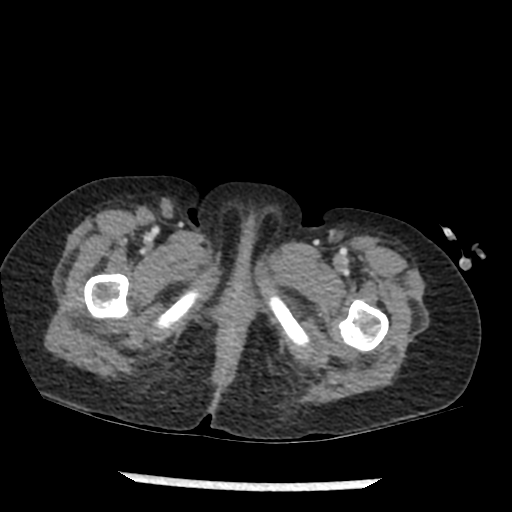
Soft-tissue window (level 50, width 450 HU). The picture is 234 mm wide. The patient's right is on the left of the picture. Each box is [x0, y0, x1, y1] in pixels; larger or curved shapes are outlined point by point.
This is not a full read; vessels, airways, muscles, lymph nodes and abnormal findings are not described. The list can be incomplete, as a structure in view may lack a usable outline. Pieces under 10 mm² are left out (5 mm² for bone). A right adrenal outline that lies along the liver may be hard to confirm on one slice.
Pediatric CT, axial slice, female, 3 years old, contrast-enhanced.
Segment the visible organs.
| Organ or tissue | Where |
|---|---|
| Right proximal femur | [84, 274, 128, 317] |
| Left proximal femur | [339, 300, 388, 350] |
| Other bones | outline 190,292 194,292 197,295 187,310 167,327 161,327 158,324 160,317 182,297; outline 273,297 278,298 283,303 307,336 308,340 304,344 302,345 296,343 286,333 270,305 271,298 |
| Skin surface | outline 120,176 170,176 204,188 234,181 260,182 286,192 310,218 341,208 353,208 383,214 415,228 461,261 466,270 480,322 479,351 467,385 449,406 427,417 354,435 321,435 283,443 251,441 210,427 170,432 133,426 83,413 51,400 32,378 1,302 1,258 25,230 62,197 90,182 |